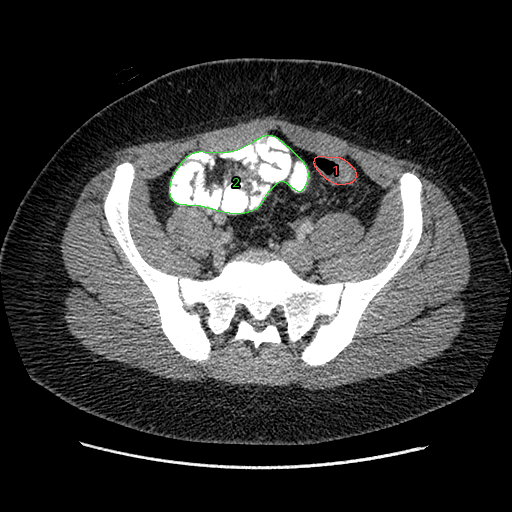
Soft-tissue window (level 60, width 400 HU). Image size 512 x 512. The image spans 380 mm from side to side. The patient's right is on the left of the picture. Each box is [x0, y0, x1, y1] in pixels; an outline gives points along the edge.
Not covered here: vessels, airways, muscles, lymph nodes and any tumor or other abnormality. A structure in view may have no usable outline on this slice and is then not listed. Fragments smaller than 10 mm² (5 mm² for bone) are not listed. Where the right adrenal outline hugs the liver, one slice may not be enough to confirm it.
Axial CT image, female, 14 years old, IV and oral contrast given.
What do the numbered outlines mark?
1: large intestine
2: small intestine
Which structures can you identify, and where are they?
Small intestine: outline 264,135 277,137 304,162 308,178 301,191 280,181 256,209 244,213 178,204 172,200 170,181 186,156 198,151 236,150
Large intestine: [313, 156, 356, 184]
Skeleton: outline 126,162 134,170 127,212 133,243 148,265 175,277 202,282 212,280 229,263 243,259 257,264 282,260 299,278 316,285 368,280 387,266 398,248 403,229 400,179 406,173 413,174 421,183 421,235 409,257 368,302 351,341 325,363 307,364 302,353 314,340 319,328 329,324 339,313 337,310 330,315 317,315 311,327 294,341 288,333 284,307 280,304 260,319 243,303 237,303 229,325 215,333 208,323 210,311 202,301 182,306 190,315 198,316 209,342 206,359 190,359 173,346 160,327 160,311 154,296 127,258 107,221 106,198 116,168; outline 242,322 249,324 253,330 258,333 262,332 268,326 275,327 279,335 279,343 277,344 276,342 262,341 256,347 254,342 250,339 235,338 239,325
Outer skin contour: outline 230,58 324,60 372,70 421,97 447,118 468,142 487,183 499,233 510,256 511,272 510,293 493,349 479,379 465,396 409,421 363,435 305,445 242,445 183,441 131,429 80,411 42,387 31,376 12,332 2,297 0,272 1,238 26,192 61,145 112,102 173,70